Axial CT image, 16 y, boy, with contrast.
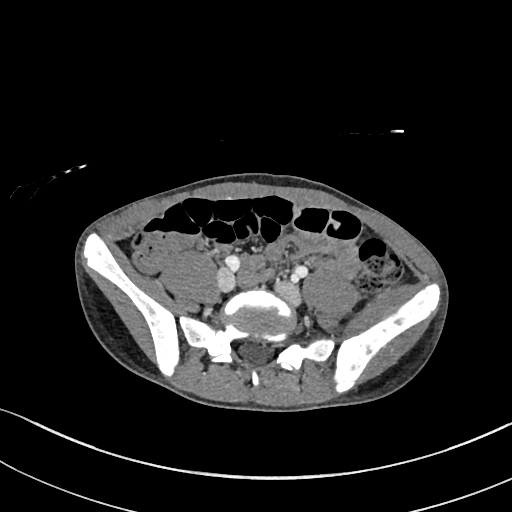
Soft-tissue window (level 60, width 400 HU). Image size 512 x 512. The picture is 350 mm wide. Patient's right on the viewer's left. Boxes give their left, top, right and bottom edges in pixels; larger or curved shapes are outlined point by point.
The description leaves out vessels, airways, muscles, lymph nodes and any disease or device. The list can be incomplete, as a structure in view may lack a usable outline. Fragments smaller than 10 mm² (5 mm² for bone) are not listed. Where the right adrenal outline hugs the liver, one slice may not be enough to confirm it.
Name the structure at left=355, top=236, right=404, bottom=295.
Large intestine.
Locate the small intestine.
Outline (271, 194) (301, 206) (349, 210) (358, 216) (363, 223) (356, 248) (360, 265) (352, 280) (330, 269) (311, 269) (296, 262) (282, 268) (268, 281) (238, 287) (239, 254) (260, 253) (265, 243) (259, 236) (237, 241) (233, 249) (223, 252) (195, 245) (186, 247) (155, 274) (145, 274) (134, 267) (130, 254) (131, 239) (151, 218) (174, 203) (187, 197) (229, 199); 64.8 cm².
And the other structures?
- Bones: outline (91, 234) (95, 234) (104, 243) (128, 279) (173, 316) (177, 334) (178, 358) (170, 375) (165, 374) (159, 367) (154, 341) (144, 315) (121, 288) (88, 265) (88, 259) (84, 255) (84, 247); outline (182, 316) (201, 322) (215, 332) (224, 332) (227, 326) (232, 325) (240, 332) (247, 334) (242, 337) (235, 337) (229, 342) (231, 349) (229, 355) (231, 357) (231, 361) (213, 361) (212, 360) (214, 357) (205, 347) (198, 347) (189, 343) (180, 324) (180, 318); outline (252, 290) (263, 290) (284, 302) (289, 308) (289, 315) (281, 315) (278, 313) (279, 310) (275, 306) (261, 307) (243, 305) (231, 314) (227, 314) (225, 312) (226, 305) (233, 297) (243, 292); left=252, top=372, right=257, bottom=384; left=265, top=334, right=284, bottom=340; outline (321, 340) (330, 340) (333, 342) (333, 347) (330, 353) (323, 360) (316, 360) (304, 357) (301, 361) (300, 366) (297, 369) (293, 366) (291, 369) (287, 369) (282, 367) (281, 364) (277, 361) (278, 356) (291, 345) (297, 344) (302, 348) (307, 348) (313, 343); outline (432, 284) (435, 284) (439, 289) (439, 297) (434, 309) (425, 318) (386, 342) (369, 359) (352, 386) (346, 390) (338, 391) (335, 375) (337, 355) (342, 343) (394, 315) (417, 293)
- Skin surface: outline (246, 172) (298, 176) (335, 188) (397, 223) (435, 258) (447, 284) (445, 320) (429, 358) (403, 386) (372, 401) (300, 411) (216, 407) (183, 397) (130, 371) (97, 340) (84, 315) (76, 282) (74, 258) (83, 232) (102, 216) (142, 198) (207, 178)